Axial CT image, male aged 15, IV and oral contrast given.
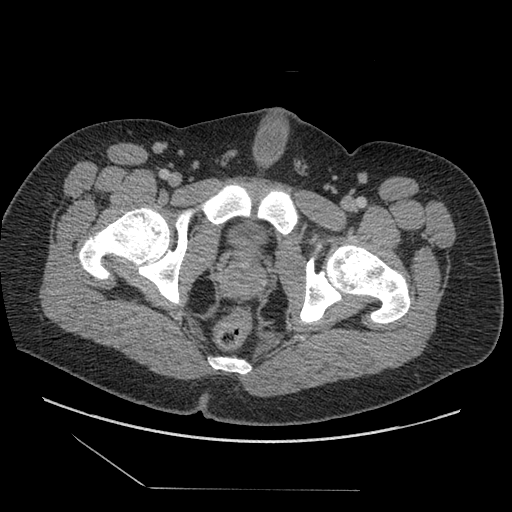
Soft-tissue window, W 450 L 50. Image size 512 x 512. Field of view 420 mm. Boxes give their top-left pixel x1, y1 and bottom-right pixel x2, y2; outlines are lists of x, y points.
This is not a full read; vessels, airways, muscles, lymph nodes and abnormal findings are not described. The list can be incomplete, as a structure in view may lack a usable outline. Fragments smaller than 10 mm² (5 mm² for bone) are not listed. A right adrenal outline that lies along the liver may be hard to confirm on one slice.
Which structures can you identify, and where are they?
Right proximal femur at outline [139, 208, 153, 210, 167, 223, 169, 243, 165, 251, 156, 260, 144, 264, 132, 262, 114, 253, 103, 253, 99, 257, 99, 264, 108, 276, 99, 278, 90, 273, 79, 259, 82, 247, 92, 236, 108, 225]; 24.8 cm². Rectum: x1=211 y1=304 x2=250 y2=352; 9.3 cm². Prostate at x1=223 y1=254 x2=266 y2=297; 10.1 cm². Urinary bladder at x1=225 y1=220 x2=267 y2=250; 6.7 cm². The left proximal femur is at outline [349, 245, 359, 246, 369, 251, 405, 278, 409, 293, 409, 308, 402, 317, 388, 323, 377, 323, 370, 315, 382, 306, 380, 299, 347, 293, 332, 283, 327, 270, 328, 260, 335, 251]; 25.4 cm². Other bones: outline [190, 211, 191, 213, 187, 222, 186, 230, 187, 246, 180, 264, 177, 280, 179, 300, 175, 303, 162, 295, 157, 286, 151, 280, 142, 275, 138, 271, 138, 268, 141, 265, 150, 264, 156, 261, 168, 249, 172, 252, 176, 249, 178, 241, 176, 222, 182, 214]; x1=203 y1=185 x2=251 y2=224; x1=208 y1=357 x2=250 y2=373; x1=258 y1=191 x2=297 y2=234; outline [312, 258, 314, 272, 318, 274, 322, 271, 328, 283, 332, 284, 336, 288, 335, 289, 340, 294, 341, 298, 329, 305, 324, 310, 322, 316, 319, 319, 313, 322, 304, 322, 300, 317, 300, 312, 305, 299, 305, 268, 306, 264]. Skin surface: outline [265, 108, 288, 110, 350, 150, 377, 141, 403, 144, 445, 158, 470, 178, 489, 216, 503, 292, 501, 326, 493, 348, 483, 360, 377, 409, 307, 425, 250, 427, 221, 423, 195, 413, 167, 413, 127, 401, 26, 353, 18, 346, 1, 290, 1, 221, 25, 178, 55, 144, 77, 130, 111, 120, 143, 118, 173, 126, 190, 126].